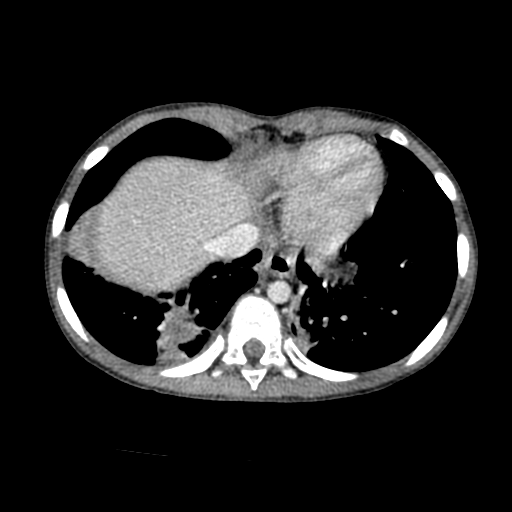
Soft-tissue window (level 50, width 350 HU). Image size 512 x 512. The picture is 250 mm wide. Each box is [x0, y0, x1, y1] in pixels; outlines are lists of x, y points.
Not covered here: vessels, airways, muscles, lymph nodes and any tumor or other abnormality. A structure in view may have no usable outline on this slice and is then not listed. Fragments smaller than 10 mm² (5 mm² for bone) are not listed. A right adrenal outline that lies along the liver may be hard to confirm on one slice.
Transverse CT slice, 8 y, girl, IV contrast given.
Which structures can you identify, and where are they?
| Structure | Location |
|---|---|
| Spinal canal | [241, 339, 266, 357] |
| Right lung | outline 66,259 82,264 83,274 90,274 93,278 97,276 105,284 138,294 158,306 165,305 162,318 155,326 155,355 151,363 138,363 116,354 88,330 74,308 64,282; outline 170,118 186,120 216,132 225,144 225,152 212,158 178,153 144,155 127,166 102,197 84,209 68,226 66,221 70,208 88,172 140,129; [187, 337, 204, 354]; outline 254,250 259,251 261,255 259,260 252,265 240,265 239,267 242,270 254,273 256,276 255,282 235,298 221,320 214,327 199,323 197,318 201,315 200,309 196,305 191,304 192,283 202,276 206,281 214,280 218,276 217,272 220,268 243,258; 31.7 cm² |
| Left lung | outline 381,138 409,151 428,170 449,201 455,223 455,281 444,311 410,351 371,369 335,369 309,356 320,338 314,339 312,332 303,324 302,309 311,307 309,294 314,286 305,282 296,268 299,262 306,265 319,279 316,285 333,300 337,290 354,286 360,278 360,266 346,253 349,242 372,219 388,184 390,159 379,143 with a hole 323,315 330,317 327,328 320,325; 47.9 cm² |
| Heart | outline 343,132 362,136 376,147 384,168 383,188 367,220 341,247 323,258 310,259 299,253 284,234 281,198 269,168 281,154 295,146; 25.3 cm² |
| Esophagus | [264, 249, 294, 278]; 1.8 cm² |
| Liver | outline 156,158 212,164 246,183 256,178 259,182 253,192 253,217 209,237 201,247 210,259 196,273 167,289 144,291 116,281 98,270 91,255 90,236 96,212 124,174 139,162; 37.0 cm² |
| Bones | [53, 203, 67, 235]; outline 59,289 62,289 65,292 69,303 85,334 85,339 80,336 66,319 57,299 57,292; [84, 147, 107, 168]; outline 219,335 223,339 223,348 209,366 203,371 183,377 172,377 165,375 163,373 165,370 179,365 183,365 201,355 209,348; [212, 370, 221, 377]; outline 249,296 267,301 277,315 281,336 280,352 285,359 282,364 273,362 261,363 260,359 265,351 265,346 255,337 251,337 241,347 246,359 244,363 227,363 223,360 228,351 228,335 232,328 236,308 242,300; [242, 369, 265, 389]; outline 289,338 299,351 311,362 324,368 350,374 352,375 352,377 346,380 331,381 300,369 292,361 284,347 285,341; [284, 370, 294, 377]; [390, 130, 406, 144]; outline 443,319 446,321 446,324 443,333 436,343 419,359 409,364 408,361 417,347 427,337 436,325; [435, 173, 455, 199]; [457, 235, 469, 275] |
| Skin surface | outline 188,102 219,103 261,114 312,106 338,106 374,112 403,125 439,158 453,177 469,216 477,245 477,270 465,314 435,358 399,381 370,393 325,401 271,403 192,399 142,389 102,371 76,351 57,322 47,291 44,241 54,204 82,156 110,128 138,112 |